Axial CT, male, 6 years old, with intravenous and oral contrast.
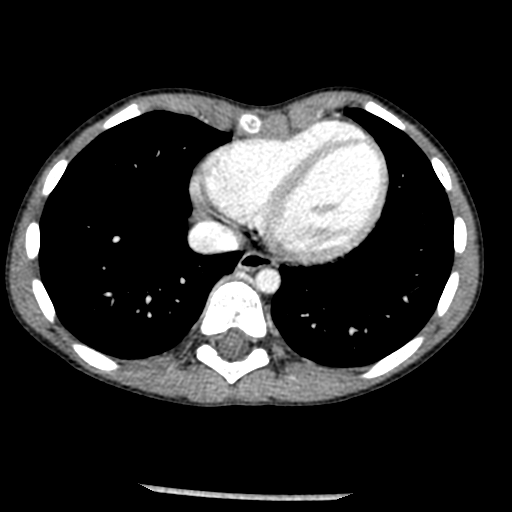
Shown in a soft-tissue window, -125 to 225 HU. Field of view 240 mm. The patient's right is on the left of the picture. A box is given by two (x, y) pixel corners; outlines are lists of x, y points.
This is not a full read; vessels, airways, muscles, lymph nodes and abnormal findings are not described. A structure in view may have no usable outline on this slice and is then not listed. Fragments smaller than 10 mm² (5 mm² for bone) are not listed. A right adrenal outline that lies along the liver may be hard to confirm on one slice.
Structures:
- Vertebral canal: outline (229, 328) (240, 328) (246, 333) (248, 337) (247, 350) (240, 358) (237, 359) (225, 357) (219, 347) (220, 334)
- Right lung: outline (154, 111) (191, 116) (230, 135) (228, 141) (205, 153) (191, 171) (187, 185) (191, 210) (186, 218) (186, 241) (192, 251) (203, 256) (239, 252) (240, 257) (233, 269) (212, 285) (198, 317) (176, 344) (153, 355) (124, 358) (104, 353) (83, 342) (58, 317) (40, 272) (40, 220) (44, 206) (66, 168) (88, 144) (106, 130); area 73.0 cm²
- Left lung: outline (348, 108) (359, 108) (381, 118) (405, 133) (424, 153) (449, 202) (453, 219) (453, 259) (432, 314) (414, 336) (371, 363) (331, 366) (300, 355) (286, 342) (272, 318) (271, 302) (282, 282) (281, 266) (310, 267) (342, 259) (368, 236) (382, 213) (390, 183) (386, 159) (372, 135) (346, 115); area 52.2 cm²
- Heart: outline (325, 119) (345, 120) (365, 131) (380, 148) (388, 172) (387, 192) (379, 214) (365, 237) (350, 250) (320, 263) (291, 263) (247, 239) (220, 217) (192, 201) (190, 183) (194, 170) (215, 148) (248, 137) (281, 139); area 45.2 cm²
- Esophagus: outline (248, 251) (256, 252) (267, 256) (271, 258) (275, 262) (275, 264) (261, 267) (252, 272) (245, 271) (238, 267) (238, 263); area 1.2 cm²
- Bone: (25, 223)-(39, 258); outline (34, 280) (38, 280) (41, 283) (52, 304) (54, 311) (52, 320) (49, 320) (44, 315) (37, 302) (32, 288) (32, 283); (43, 160)-(66, 194); outline (76, 344) (85, 346) (101, 354) (111, 360) (116, 365) (116, 367) (110, 370) (103, 370) (89, 364) (74, 349) (74, 345); (104, 104)-(139, 128); outline (203, 345) (211, 347) (222, 360) (229, 363) (243, 361) (255, 349) (264, 350) (268, 361) (266, 364) (250, 370) (232, 383) (230, 383) (220, 373) (197, 357) (197, 350); outline (234, 281) (248, 286) (256, 293) (266, 325) (265, 333) (262, 336) (251, 336) (237, 326) (231, 326) (222, 332) (212, 334) (206, 334) (202, 331) (202, 323) (213, 293) (220, 286); (239, 114)-(260, 133); outline (416, 338) (422, 339) (420, 344) (415, 351) (403, 361) (380, 375) (374, 377) (364, 376) (381, 360); outline (368, 102) (373, 102) (395, 116) (404, 125) (404, 127) (402, 129) (366, 109) (366, 104); (432, 158)-(451, 189); outline (454, 272) (456, 272) (458, 275) (458, 284) (450, 304) (444, 313) (440, 315) (438, 313) (438, 303) (450, 276); (454, 217)-(466, 252)
- Body surface (skin): outline (334, 86) (358, 88) (375, 94) (415, 120) (448, 154) (473, 201) (483, 242) (483, 278) (479, 296) (460, 329) (427, 360) (382, 387) (334, 403) (202, 407) (146, 397) (95, 379) (46, 348) (20, 324) (1, 281) (1, 266) (12, 226) (38, 171) (61, 143) (87, 120) (128, 96) (160, 88) (190, 88) (243, 102) (268, 104)